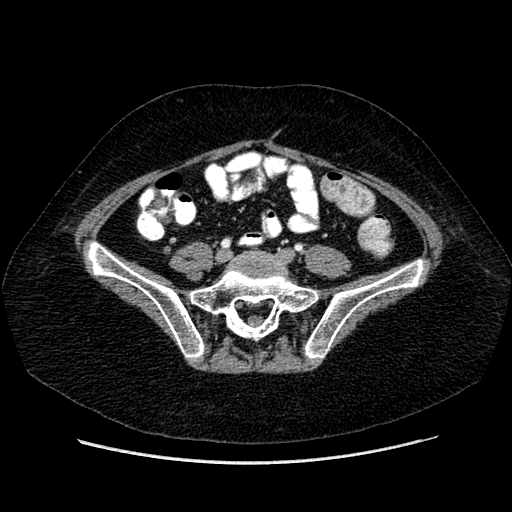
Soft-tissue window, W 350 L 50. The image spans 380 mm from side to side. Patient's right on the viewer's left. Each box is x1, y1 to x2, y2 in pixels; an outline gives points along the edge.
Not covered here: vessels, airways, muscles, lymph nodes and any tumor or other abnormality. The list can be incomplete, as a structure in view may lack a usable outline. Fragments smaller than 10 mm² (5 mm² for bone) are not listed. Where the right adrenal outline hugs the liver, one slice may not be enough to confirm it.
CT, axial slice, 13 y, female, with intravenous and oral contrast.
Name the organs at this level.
Small intestine and large intestine.
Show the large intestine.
Outline [175, 170, 181, 171, 185, 177, 183, 189, 191, 195, 195, 202, 197, 210, 195, 219, 189, 225, 182, 225, 176, 221, 168, 223, 163, 227, 163, 236, 158, 240, 150, 241, 136, 229, 136, 221, 140, 214, 138, 197, 148, 184]; outline [329, 170, 343, 173, 369, 188, 375, 194, 376, 204, 370, 215, 385, 216, 392, 225, 395, 237, 394, 246, 386, 257, 371, 257, 362, 252, 358, 245, 360, 225, 369, 215, 364, 217, 348, 215, 323, 196, 320, 190, 320, 180, 324, 173]; 33.3 cm².
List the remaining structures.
Small intestine: outline [252, 151, 265, 156, 282, 156, 291, 164, 301, 163, 310, 170, 319, 206, 317, 229, 298, 234, 287, 228, 285, 223, 295, 213, 295, 208, 288, 187, 288, 175, 285, 172, 269, 187, 245, 199, 220, 202, 213, 198, 204, 177, 207, 166, 211, 162, 222, 166, 235, 156]; outline [269, 208, 271, 208, 275, 212, 279, 219, 281, 224, 280, 234, 276, 237, 270, 237, 262, 244, 254, 247, 242, 247, 236, 245, 237, 241, 245, 232, 260, 232, 262, 230, 261, 216, 262, 213]; 31.4 cm²
Bones: outline [94, 242, 102, 246, 129, 269, 146, 279, 169, 288, 176, 294, 201, 339, 203, 350, 198, 356, 190, 357, 182, 352, 161, 310, 141, 289, 118, 277, 94, 273, 93, 263, 89, 257, 90, 245]; outline [229, 271, 238, 272, 253, 280, 279, 276, 286, 282, 314, 291, 317, 298, 303, 309, 295, 311, 283, 309, 277, 316, 276, 327, 265, 335, 257, 338, 242, 336, 229, 327, 226, 315, 222, 311, 213, 313, 212, 310, 204, 309, 192, 302, 190, 296, 194, 290, 208, 288, 218, 283] with a hole [269, 297, 274, 300, 274, 305, 266, 320, 257, 328, 247, 326, 233, 307, 237, 299, 255, 303]; outline [416, 260, 421, 260, 422, 267, 416, 285, 389, 289, 370, 297, 361, 305, 358, 305, 344, 320, 323, 357, 310, 357, 307, 355, 306, 345, 336, 294, 372, 284, 401, 270]
Skin surface: outline [204, 84, 312, 84, 335, 88, 387, 111, 428, 146, 511, 260, 510, 293, 499, 332, 487, 363, 474, 383, 444, 403, 389, 425, 318, 441, 242, 447, 205, 441, 177, 441, 139, 433, 75, 404, 30, 373, 14, 338, 1, 292, 2, 276, 16, 247, 65, 180, 119, 120, 157, 96]